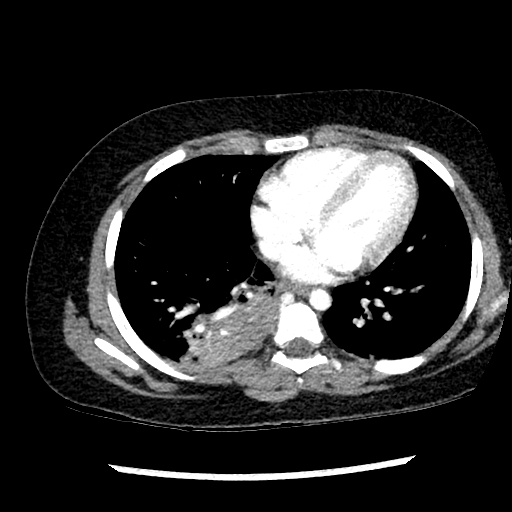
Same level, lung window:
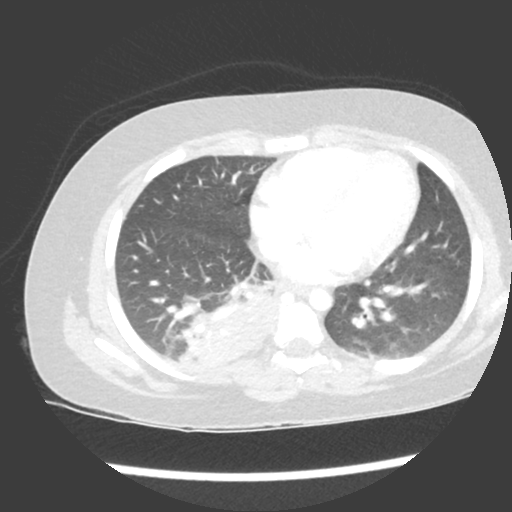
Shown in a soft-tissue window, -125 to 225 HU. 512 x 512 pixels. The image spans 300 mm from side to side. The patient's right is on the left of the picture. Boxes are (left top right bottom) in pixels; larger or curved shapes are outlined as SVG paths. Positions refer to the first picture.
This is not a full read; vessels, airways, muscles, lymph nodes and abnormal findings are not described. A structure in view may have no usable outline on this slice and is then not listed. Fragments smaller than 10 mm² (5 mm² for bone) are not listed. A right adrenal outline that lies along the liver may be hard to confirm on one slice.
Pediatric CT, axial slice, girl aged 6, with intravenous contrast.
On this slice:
Right lung: outline M203 156H263L273 160L259 176L247 208V247L254 261L247 275L241 279L235 275L228 289L216 293L221 297L220 304L211 310L203 308L201 301L208 299L212 291L200 297L185 295L180 306L169 305L165 312L171 320L161 338L165 349L160 352L140 336L122 306L116 282L118 239L128 211L159 174Z with a hole M238 170L241 173L232 184L231 176Z with a hole M164 295L166 301L163 304L151 300Z; (173 322 186 331)
Heart: outline M326 145L372 146L402 156L415 175L417 195L403 235L375 268L349 283L318 287L287 277L266 259L253 236L250 210L260 180L274 164L297 152Z
Spinal canal: (286 337 314 358)
Esophagus: (296 287 311 298)
Left lung: outline M419 163L447 187L467 228L471 254L465 298L451 324L422 349L410 354L396 349L394 342L385 353H374L368 347L364 351L352 347L347 349L330 336L324 325V318L334 305V291L339 286L356 282L368 286L372 282V274L404 241L420 199L416 172Z with a hole M425 231L428 233L426 238L417 243L412 252L405 254L406 247Z with a hole M424 281L428 285L413 296L404 293L391 297L377 293L385 283L404 287Z with a hole M362 295L380 296L396 318L384 322L378 310L374 309L377 325L368 323L361 330L356 328L351 319L361 310L357 300Z
Skeleton: outline M97 338L105 340L131 358L138 365L137 369L130 367L121 360L102 350L94 341Z; outline M118 211L121 212V222L115 244L113 260L111 265L107 266L105 260V246L107 233L111 221Z; outline M108 294H110L116 300L129 325L143 344L164 363L177 372L192 379L179 378L166 373L148 363L132 349L120 333L113 320L108 305Z; outline M178 150H182L185 154L180 161L167 167L150 179H145L148 171L154 164Z; (265 136 307 151); outline M278 352H281L288 359H306L312 358L319 354L325 356L327 361L325 363L312 366L298 373L291 368L283 366L272 360L274 355Z; (274 303 322 345); (298 378 302 382); (334 362 339 368); (375 357 423 373); outline M408 146L422 150L434 157L447 170L453 180V185H449L427 164L417 157L407 147Z; outline M475 238H477L480 241L482 247V280L477 299L472 309L466 315V306L470 288L472 269V248Z
Outer skin contour: outline M353 88L419 96L458 113L477 130L495 168L510 213V299L485 367L466 394L414 411L332 423L189 429L147 425L84 407L63 398L48 385L36 367L28 336L25 308L28 265L40 226L57 191L76 164L103 137L140 114L179 102Z